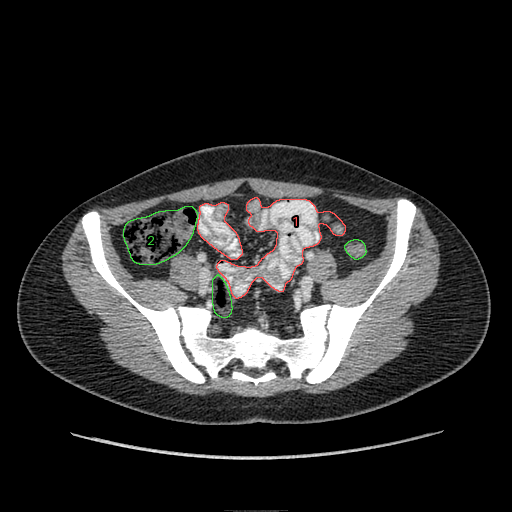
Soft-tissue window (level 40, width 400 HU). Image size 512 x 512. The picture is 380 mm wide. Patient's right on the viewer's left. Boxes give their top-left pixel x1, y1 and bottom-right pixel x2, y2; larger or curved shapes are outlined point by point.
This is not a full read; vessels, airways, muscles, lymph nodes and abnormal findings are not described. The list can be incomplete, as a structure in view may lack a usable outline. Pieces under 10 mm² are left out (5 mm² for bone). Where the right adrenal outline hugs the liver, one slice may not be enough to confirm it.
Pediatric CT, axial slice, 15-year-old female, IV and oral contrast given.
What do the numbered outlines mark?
1: small bowel
2: large bowel
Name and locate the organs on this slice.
| Structure | Location |
|---|---|
| Small bowel | x1=197 y1=202 x2=242 y2=259; outline [254, 197, 259, 199, 262, 207, 279, 199, 309, 200, 318, 212, 334, 213, 345, 225, 345, 231, 342, 235, 335, 235, 325, 224, 320, 223, 319, 242, 303, 249, 303, 261, 295, 268, 283, 291, 274, 289, 261, 277, 257, 277, 244, 295, 235, 298, 228, 282, 216, 268, 217, 263, 225, 260, 238, 266, 254, 266, 276, 244, 277, 233, 274, 230, 256, 231, 248, 223, 251, 215, 246, 210, 246, 204] |
| Large bowel | outline [184, 206, 192, 206, 197, 212, 193, 233, 186, 245, 175, 255, 156, 264, 134, 262, 123, 237, 125, 224, 130, 220, 145, 217, 158, 211, 177, 210]; x1=212 y1=274 x2=232 y2=317; x1=344 y1=239 x2=366 y2=259 |
| Bone | outline [402, 199, 415, 207, 404, 261, 356, 322, 336, 368, 318, 383, 310, 383, 306, 379, 313, 369, 310, 367, 306, 367, 300, 377, 292, 377, 288, 363, 280, 357, 270, 357, 260, 367, 246, 365, 241, 358, 232, 357, 213, 378, 207, 368, 195, 360, 180, 334, 178, 339, 184, 354, 204, 381, 197, 383, 185, 378, 167, 358, 151, 322, 96, 269, 82, 225, 86, 214, 97, 213, 104, 257, 116, 281, 145, 308, 156, 311, 173, 308, 181, 332, 180, 306, 206, 309, 210, 318, 205, 335, 213, 339, 229, 339, 249, 329, 280, 340, 291, 340, 304, 337, 300, 317, 304, 310, 327, 304, 331, 308, 334, 305, 354, 307, 364, 303, 375, 291, 393, 259, 397, 203] with a hole [330, 308, 331, 311, 327, 325, 329, 330, 328, 333, 325, 331, 323, 325, 325, 323, 327, 311] with a hole [328, 333, 329, 345, 324, 354, 323, 343]; outline [234, 372, 242, 373, 254, 379, 260, 378, 267, 373, 272, 372, 275, 375, 275, 377, 267, 381, 260, 381, 257, 384, 255, 384, 252, 381, 243, 381, 233, 378, 232, 375] |
| Body surface (skin) | outline [259, 143, 298, 146, 355, 164, 419, 194, 458, 228, 479, 260, 490, 302, 485, 337, 466, 364, 401, 401, 354, 417, 320, 423, 195, 425, 153, 417, 99, 398, 59, 379, 38, 363, 24, 344, 18, 328, 18, 291, 34, 252, 68, 213, 97, 194, 178, 156, 215, 146] |